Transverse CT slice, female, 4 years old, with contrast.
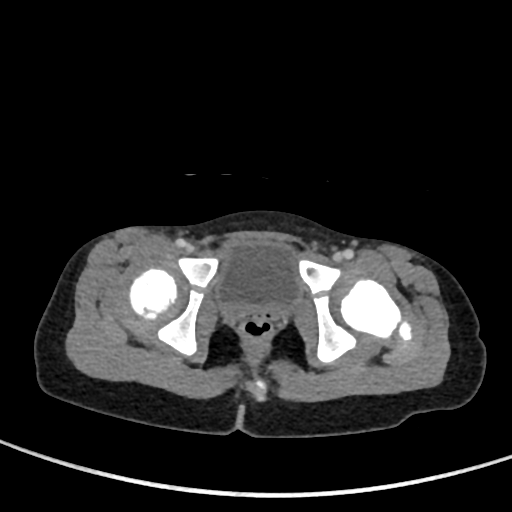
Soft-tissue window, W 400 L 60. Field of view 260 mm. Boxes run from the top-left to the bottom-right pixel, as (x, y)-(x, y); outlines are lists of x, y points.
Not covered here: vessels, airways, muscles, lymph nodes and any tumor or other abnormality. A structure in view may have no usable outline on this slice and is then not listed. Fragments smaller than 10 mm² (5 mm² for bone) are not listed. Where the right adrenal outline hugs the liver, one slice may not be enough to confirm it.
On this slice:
Bladder: outline (246, 240) (282, 242) (292, 249) (302, 283) (302, 295) (295, 305) (271, 309) (224, 309) (219, 304) (215, 288) (226, 254) (235, 243)
Rectum: outline (250, 320) (266, 320) (273, 327) (271, 342) (265, 354) (258, 359) (251, 359) (246, 355) (239, 337) (238, 326) (241, 323)
Uterus with cervix: (241, 310)-(272, 320)
Head of the right femur: outline (151, 268) (167, 272) (173, 278) (177, 290) (176, 300) (164, 313) (152, 320) (143, 318) (135, 313) (129, 301) (129, 289) (132, 282) (141, 272)
Upper left femur: outline (361, 280) (372, 280) (383, 287) (399, 309) (401, 319) (388, 337) (384, 338) (352, 327) (342, 316) (341, 301) (355, 284); (399, 322)-(411, 339)
Remaining bones: outline (192, 290) (202, 294) (203, 296) (197, 309) (194, 325) (196, 349) (193, 353) (188, 355) (182, 353) (160, 339) (158, 332) (164, 326) (177, 319) (186, 310) (190, 300) (190, 292); outline (182, 258) (214, 258) (217, 260) (215, 273) (204, 287) (190, 282) (179, 265) (178, 262); (256, 381)-(264, 389); outline (302, 260) (307, 260) (323, 266) (334, 268) (339, 270) (340, 273) (329, 289) (320, 290) (315, 293) (312, 293) (310, 287) (304, 281) (300, 274) (299, 263); outline (323, 296) (327, 296) (329, 314) (334, 323) (355, 339) (355, 345) (352, 348) (345, 351) (330, 362) (323, 362) (317, 356) (319, 327) (318, 314) (314, 298) (320, 298)
Body surface (skin): outline (250, 210) (288, 212) (347, 234) (401, 244) (442, 265) (467, 294) (479, 323) (485, 349) (485, 370) (475, 394) (454, 409) (419, 415) (381, 431) (302, 440) (262, 440) (237, 434) (201, 435) (141, 425) (71, 405) (43, 390) (34, 364) (36, 330) (60, 274) (79, 248) (97, 236) (119, 228) (192, 224)